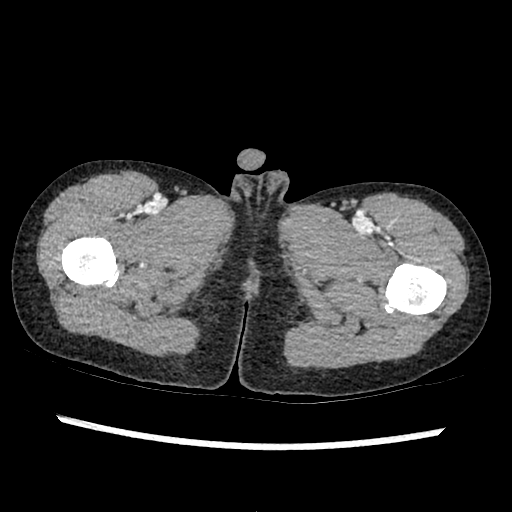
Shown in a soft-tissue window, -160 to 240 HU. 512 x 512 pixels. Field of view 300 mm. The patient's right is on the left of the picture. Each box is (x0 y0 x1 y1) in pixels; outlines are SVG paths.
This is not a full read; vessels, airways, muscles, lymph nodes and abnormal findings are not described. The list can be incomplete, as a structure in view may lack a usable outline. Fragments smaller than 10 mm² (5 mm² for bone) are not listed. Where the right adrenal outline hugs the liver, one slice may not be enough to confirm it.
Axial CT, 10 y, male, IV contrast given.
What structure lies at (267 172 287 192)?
Gonad (testis).
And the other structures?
Bones: (61 237 118 287); outline M403 263L428 267L445 280V295L441 303L432 311L423 314H411L397 308H394L390 313L386 311L384 306L389 302L385 296L388 281L394 270Z
Skin surface: outline M250 150L258 152L270 168L284 175L294 197L362 182H399L424 186L447 198L475 232L489 269V310L473 342L449 363L404 385L341 397H297L258 393L235 380L209 390L145 383L56 357L30 338L14 304L12 260L22 221L50 183L66 171L87 162L137 160L175 168L215 188L224 189L234 179L241 156Z